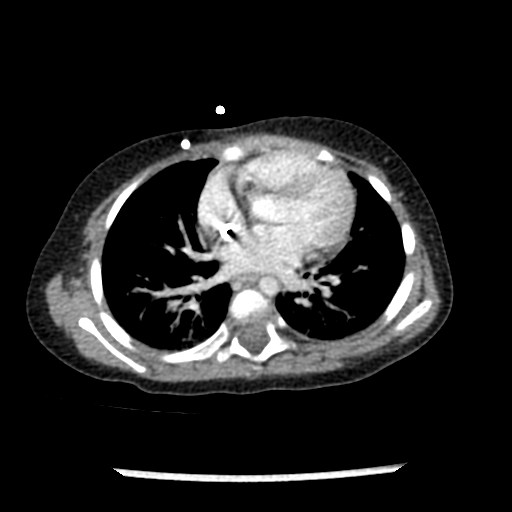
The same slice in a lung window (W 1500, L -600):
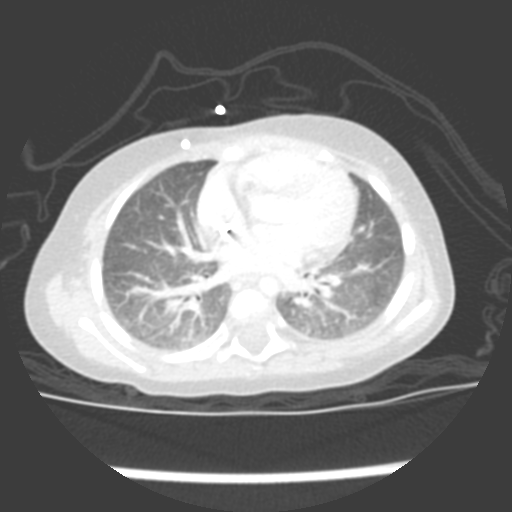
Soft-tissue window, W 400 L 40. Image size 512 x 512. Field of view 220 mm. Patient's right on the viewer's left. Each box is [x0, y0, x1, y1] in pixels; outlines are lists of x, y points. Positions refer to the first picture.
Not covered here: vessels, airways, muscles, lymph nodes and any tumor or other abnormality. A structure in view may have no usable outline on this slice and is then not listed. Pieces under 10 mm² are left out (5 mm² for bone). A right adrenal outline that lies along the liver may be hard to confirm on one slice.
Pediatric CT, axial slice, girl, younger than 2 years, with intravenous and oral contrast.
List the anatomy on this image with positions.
| Organ or tissue | Where |
|---|---|
| Spinal canal | [240, 323, 269, 351] |
| Right lung | outline 202,159 212,159 215,164 206,176 197,201 195,223 200,249 195,249 186,240 182,250 195,262 215,262 216,268 207,276 193,273 188,283 166,287 160,293 169,298 168,307 173,312 187,311 191,319 175,346 156,347 132,335 114,316 102,281 104,245 118,213 137,189 169,166; [194, 285, 230, 334]; 27.1 cm² |
| Left lung | outline 351,175 366,181 395,217 401,234 403,269 391,298 373,320 341,336 322,337 308,327 290,324 276,303 279,298 290,296 296,305 309,311 314,310 318,302 333,306 332,299 345,274 331,271 328,267 352,239 357,210 358,191; 15.9 cm² |
| Heart | outline 278,149 291,149 317,162 340,168 348,176 353,189 347,239 322,263 300,274 260,272 220,259 206,243 198,222 200,196 215,168; 28.8 cm² |
| Esophagus | [237, 273, 260, 287] |
| Bones | outline 82,317 86,317 89,319 101,336 116,350 145,369 141,372 138,371 113,354 92,333 79,325 78,322; [91, 260, 101, 303]; [100, 312, 131, 347]; outline 136,182 135,187 124,200 111,223 107,227 106,220 112,206 123,191; outline 223,324 225,326 227,335 224,341 210,355 200,359 193,359 180,362 171,362 164,359 165,356 189,350 203,343 214,335; outline 268,324 271,324 273,326 277,336 284,344 287,345 285,348 259,361 255,361 248,357 243,357 238,353 230,353 225,359 221,361 218,359 218,354 220,352 223,353 229,350 232,344 232,340 234,338 236,338 238,343 253,356 260,354 270,341 270,335 267,329; [222, 145, 244, 161]; [231, 290, 265, 317]; [278, 318, 284, 325]; [316, 150, 333, 161]; [370, 178, 388, 198]; [386, 273, 413, 320]; outline 426,300 431,302 427,310 403,328 397,329 397,326 416,307; [402, 224, 414, 253] |
| Skin surface | outline 289,117 315,117 357,126 385,143 413,176 433,213 449,275 449,308 442,324 428,340 410,353 350,379 248,391 216,389 187,395 150,392 125,381 93,377 71,367 40,342 27,315 26,298 34,267 75,190 98,165 147,138 184,130 229,129 |